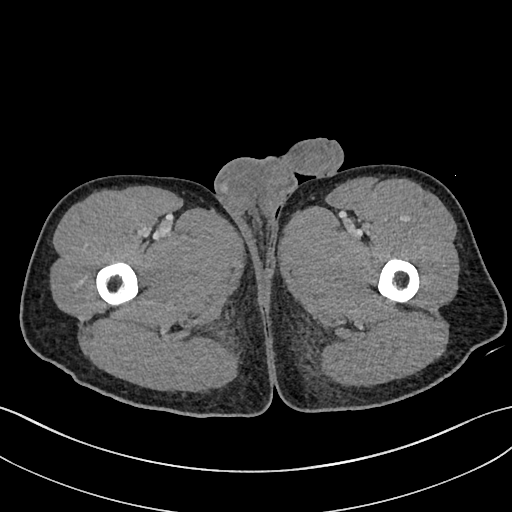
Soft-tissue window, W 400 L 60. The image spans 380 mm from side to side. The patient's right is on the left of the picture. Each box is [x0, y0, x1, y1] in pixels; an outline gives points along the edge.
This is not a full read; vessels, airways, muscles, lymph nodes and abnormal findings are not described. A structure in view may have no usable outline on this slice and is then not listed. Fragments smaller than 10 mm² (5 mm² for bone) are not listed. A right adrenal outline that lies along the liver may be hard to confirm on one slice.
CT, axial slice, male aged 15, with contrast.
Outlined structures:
[{"structure": "gonad", "location": ["outline 272,156 287,167 296,184 269,214 264,213 257,203 242,210 234,209 217,195 214,190 216,176 229,162 238,158 265,160"], "area": "area 18.9 cm²"},
{"structure": "bone", "location": ["[96, 262, 138, 304]", "[378, 259, 419, 301]"]},
{"structure": "body surface (skin)", "location": ["outline 314,138 336,143 344,162 350,167 392,164 424,172 446,187 460,205 507,311 507,323 495,340 473,352 449,376 413,397 367,409 305,412 276,399 257,415 191,417 136,407 99,393 77,382 29,347 20,326 20,302 26,272 46,219 69,192 97,178 124,174 180,178 208,186 226,164 237,158 277,156 299,142"]}]